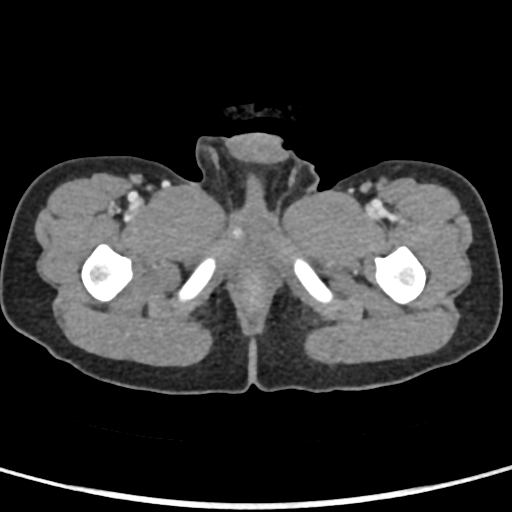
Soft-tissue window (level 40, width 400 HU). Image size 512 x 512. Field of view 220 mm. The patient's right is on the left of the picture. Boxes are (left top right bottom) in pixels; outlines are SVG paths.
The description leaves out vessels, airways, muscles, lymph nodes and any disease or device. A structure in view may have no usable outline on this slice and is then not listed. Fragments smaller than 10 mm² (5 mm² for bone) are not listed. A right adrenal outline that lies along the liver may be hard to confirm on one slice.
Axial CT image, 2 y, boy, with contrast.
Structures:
Right proximal femur: (81 243 133 302). The left proximal femur is at (374 245 426 304). Other bones at outline M209 258L213 260L214 268L207 282L193 297L188 299H181L180 291L184 285L197 268Z; outline M298 259L305 262L309 266L319 280L330 292L331 298L328 301H321L314 297L301 282L295 272V263Z. Skin surface: outline M234 129L261 130L275 135L327 180L340 178L360 166L390 160L430 162L451 169L466 179L486 208L499 255L502 307L491 337L476 351L454 363L384 387L332 392L249 390L176 395L132 389L96 379L55 357L1 318V241L22 195L43 172L71 159L106 155L144 158L179 172H188L194 166L198 147L204 139Z.